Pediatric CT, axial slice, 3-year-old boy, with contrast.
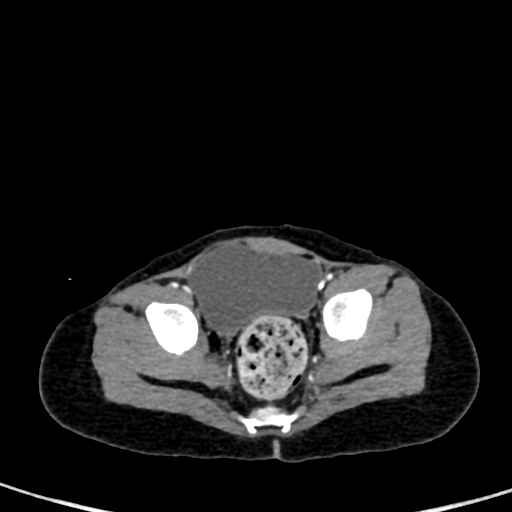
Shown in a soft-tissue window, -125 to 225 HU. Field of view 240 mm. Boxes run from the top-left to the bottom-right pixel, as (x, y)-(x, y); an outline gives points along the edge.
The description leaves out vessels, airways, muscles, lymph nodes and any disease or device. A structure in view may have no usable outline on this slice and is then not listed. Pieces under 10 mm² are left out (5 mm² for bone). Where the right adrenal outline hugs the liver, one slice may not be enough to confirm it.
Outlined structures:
| Organ or tissue | Where |
|---|---|
| Urinary bladder | outline (232, 243) (317, 261) (321, 277) (316, 289) (316, 303) (309, 314) (293, 317) (262, 313) (233, 333) (224, 334) (212, 329) (198, 305) (190, 283) (190, 272) (206, 254) |
| Rectum | outline (265, 314) (295, 321) (304, 334) (308, 349) (308, 364) (300, 383) (290, 393) (276, 400) (260, 400) (249, 395) (239, 383) (236, 368) (235, 350) (239, 332) (246, 324) |
| Bones | (146, 302)-(197, 353); outline (269, 414) (292, 416) (293, 419) (286, 430) (284, 430) (279, 425) (264, 422) (257, 425) (253, 431) (250, 431) (247, 428) (245, 420) (251, 418) (262, 420) (266, 415); (324, 290)-(371, 339) |
| Skin surface | outline (251, 224) (293, 224) (326, 232) (401, 264) (445, 298) (466, 326) (479, 363) (477, 392) (461, 419) (442, 436) (420, 445) (380, 453) (285, 463) (133, 453) (77, 435) (50, 415) (40, 396) (39, 367) (44, 347) (62, 319) (97, 299) (154, 258) (209, 232) |